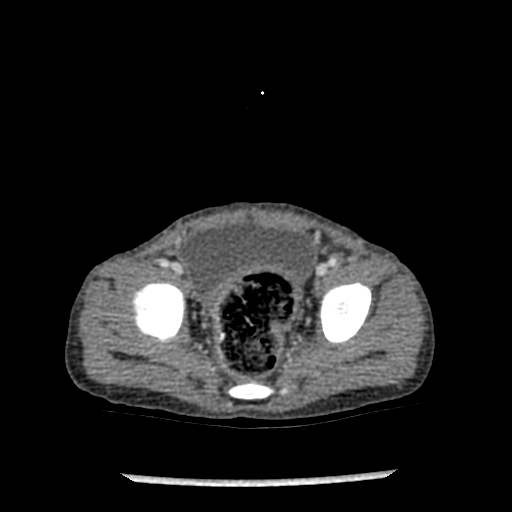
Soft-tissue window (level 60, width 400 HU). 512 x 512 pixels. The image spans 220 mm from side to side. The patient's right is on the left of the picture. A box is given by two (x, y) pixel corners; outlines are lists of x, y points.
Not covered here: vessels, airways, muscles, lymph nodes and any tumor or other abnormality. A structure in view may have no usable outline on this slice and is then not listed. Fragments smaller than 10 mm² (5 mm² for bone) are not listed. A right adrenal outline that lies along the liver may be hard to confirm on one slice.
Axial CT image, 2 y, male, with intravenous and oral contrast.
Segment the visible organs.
Bladder: outline (240, 219) (278, 222) (307, 232) (317, 245) (317, 258) (306, 279) (296, 281) (280, 269) (257, 266) (236, 274) (206, 298) (196, 296) (186, 267) (176, 254) (182, 239) (197, 226). Rectum: outline (228, 285) (234, 286) (241, 299) (251, 309) (283, 333) (284, 347) (281, 359) (276, 369) (261, 379) (235, 377) (225, 371) (218, 360) (212, 336) (212, 312) (218, 297). Large bowel: outline (257, 268) (270, 268) (284, 273) (302, 291) (297, 313) (291, 324) (286, 328) (269, 320) (251, 307) (243, 298) (234, 281) (238, 275). Bone at (134, 284)-(183, 340); (229, 383)-(271, 398); (321, 283)-(371, 342). Body surface (skin) at outline (230, 202) (281, 202) (306, 208) (350, 228) (396, 256) (421, 285) (433, 320) (433, 357) (421, 384) (408, 395) (392, 401) (291, 421) (188, 417) (118, 405) (79, 387) (66, 365) (66, 332) (72, 305) (86, 277) (101, 262) (143, 242) (178, 218).